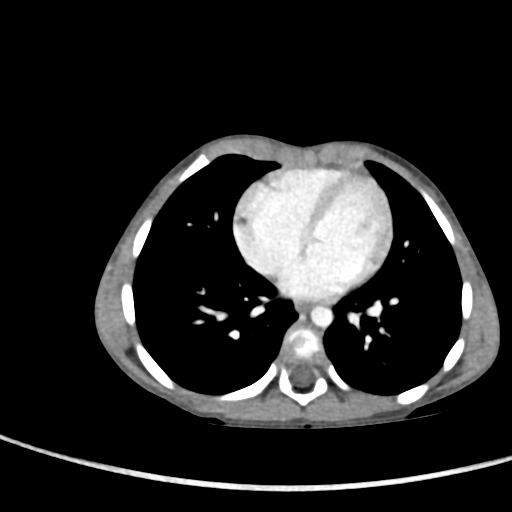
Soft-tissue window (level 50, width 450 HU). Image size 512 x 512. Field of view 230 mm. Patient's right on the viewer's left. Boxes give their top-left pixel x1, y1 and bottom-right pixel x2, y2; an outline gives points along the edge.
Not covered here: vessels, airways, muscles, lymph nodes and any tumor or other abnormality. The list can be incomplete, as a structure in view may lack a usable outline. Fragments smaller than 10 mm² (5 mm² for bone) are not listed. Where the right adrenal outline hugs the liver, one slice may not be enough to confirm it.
Pediatric CT, axial slice, 4 y, girl, with contrast.
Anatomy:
[{"structure": "right lung", "location": ["outline [231, 154, 276, 164, 246, 185, 231, 214, 231, 237, 241, 259, 275, 290, 270, 297, 257, 293, 255, 297, 259, 302, 247, 312, 247, 317, 253, 320, 261, 316, 269, 304, 277, 302, 289, 302, 296, 317, 283, 332, 275, 356, 260, 377, 232, 391, 205, 393, 175, 381, 146, 348, 136, 322, 134, 276, 152, 225, 170, 197, 191, 176, 218, 158] with a hole [197, 303, 225, 309, 232, 317, 214, 322, 211, 316, 194, 307] with a hole [197, 317, 208, 321, 203, 326, 192, 326, 189, 323] with a hole [232, 327, 240, 331, 236, 342, 225, 337]"]},
{"structure": "heart", "location": ["outline [292, 167, 360, 172, 375, 181, 387, 201, 391, 238, 383, 260, 366, 280, 331, 300, 294, 299, 282, 294, 266, 276, 248, 263, 236, 242, 234, 218, 246, 190, 263, 176]"]},
{"structure": "spinal canal", "location": ["outline [298, 363, 307, 364, 313, 371, 314, 379, 308, 387, 297, 387, 292, 383, 290, 379, 291, 369]"]},
{"structure": "esophagus", "location": ["x1=295 y1=301 x2=312 y2=312"]},
{"structure": "left lung", "location": ["outline [371, 162, 395, 173, 423, 199, 451, 247, 461, 281, 461, 318, 456, 339, 432, 375, 398, 393, 374, 393, 351, 385, 336, 370, 324, 344, 326, 331, 336, 319, 335, 308, 342, 299, 375, 276, 386, 261, 394, 241, 392, 206, 385, 189, 368, 167] with a hole [393, 295, 400, 302, 391, 308, 386, 306, 382, 314, 382, 324, 392, 335, 390, 338, 377, 332, 372, 318, 362, 318, 364, 330, 361, 336, 345, 321, 346, 307, 361, 310, 377, 297, 385, 303] with a hole [368, 331, 374, 340, 370, 349, 364, 352, 361, 349, 362, 337]"]},
{"structure": "bones", "location": ["x1=121 y1=284 x2=134 y2=324", "x1=133 y1=220 x2=150 y2=256", "outline [138, 345, 140, 345, 146, 351, 163, 371, 170, 380, 172, 387, 170, 388, 163, 385, 148, 371, 138, 355]", "x1=180 y1=154 x2=208 y2=180", "outline [272, 364, 275, 365, 276, 372, 260, 392, 254, 396, 239, 400, 220, 399, 227, 394, 230, 394, 255, 383, 269, 370]", "outline [282, 369, 286, 371, 287, 378, 291, 386, 291, 390, 295, 394, 308, 394, 312, 392, 319, 378, 322, 378, 325, 381, 326, 389, 323, 393, 311, 399, 303, 405, 280, 389, 279, 382]", "outline [302, 329, 309, 330, 317, 338, 319, 348, 307, 357, 297, 355, 295, 350, 296, 346, 302, 338, 299, 336, 295, 337, 292, 340, 289, 340, 288, 338, 293, 332]", "x1=328 y1=366 x2=347 y2=389", "x1=398 y1=385 x2=427 y2=404", "outline [423, 192, 432, 199, 448, 221, 454, 236, 453, 243, 446, 236, 430, 208]", "x1=444 y1=339 x2=463 y2=370", "x1=462 y1=282 x2=472 y2=318"]},
{"structure": "skin surface", "location": ["outline [234, 136, 260, 136, 291, 144, 362, 142, 398, 157, 421, 173, 450, 208, 491, 290, 499, 323, 499, 344, 488, 368, 465, 387, 401, 419, 369, 425, 301, 429, 240, 427, 222, 423, 192, 413, 130, 378, 110, 356, 96, 328, 95, 300, 107, 262, 139, 208, 165, 176, 199, 148]"]}]